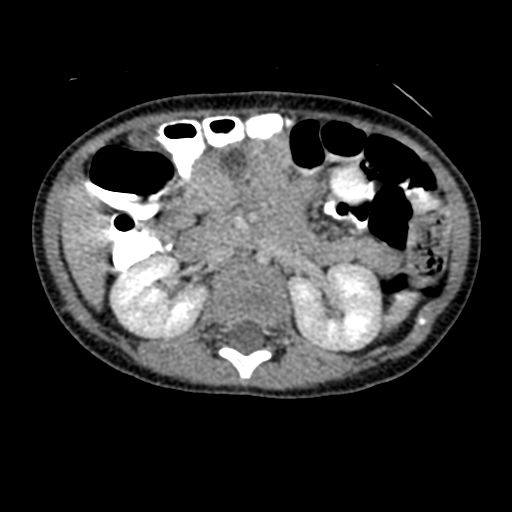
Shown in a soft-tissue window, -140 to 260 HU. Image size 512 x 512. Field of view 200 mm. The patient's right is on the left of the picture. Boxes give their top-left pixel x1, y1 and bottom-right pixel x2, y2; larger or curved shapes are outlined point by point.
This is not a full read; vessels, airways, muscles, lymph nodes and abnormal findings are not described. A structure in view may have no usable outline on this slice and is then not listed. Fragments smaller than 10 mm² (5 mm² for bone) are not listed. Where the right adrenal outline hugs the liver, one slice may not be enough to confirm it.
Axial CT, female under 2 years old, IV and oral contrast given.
Structures:
| Label | Position |
|---|---|
| Liver | outline [78, 171, 81, 171, 87, 190, 107, 217, 110, 237, 104, 272, 103, 299, 97, 310, 78, 287, 66, 261, 61, 238, 65, 197] |
| Large bowel | outline [266, 113, 283, 114, 293, 122, 268, 137, 208, 148, 193, 163, 191, 175, 176, 180, 160, 198, 161, 206, 155, 220, 173, 238, 173, 249, 169, 253, 148, 255, 117, 273, 112, 272, 109, 267, 113, 242, 109, 214, 86, 182, 86, 170, 94, 152, 111, 142, 140, 149, 155, 148, 159, 144, 157, 128, 172, 120, 200, 120, 222, 115, 248, 117]; outline [440, 209, 446, 209, 449, 212, 450, 221, 449, 250, 443, 274, 430, 287, 414, 288, 396, 297, 386, 297, 382, 291, 382, 280, 404, 264, 410, 246, 413, 219, 420, 214] |
| Right kidney | outline [154, 256, 170, 257, 177, 263, 175, 274, 160, 283, 170, 306, 191, 286, 202, 284, 207, 288, 207, 296, 193, 323, 183, 332, 165, 338, 145, 337, 125, 328, 118, 321, 109, 299, 110, 290, 121, 273] |
| Gallbladder | x1=129 y1=127 x2=156 y2=146 |
| Small bowel | outline [310, 117, 340, 119, 393, 136, 419, 152, 433, 169, 444, 203, 411, 217, 405, 255, 395, 269, 383, 275, 362, 261, 319, 264, 294, 245, 294, 225, 282, 213, 262, 215, 249, 210, 233, 216, 202, 215, 178, 237, 159, 221, 164, 196, 178, 182, 193, 177, 197, 162, 206, 153, 233, 144, 272, 138, 297, 121] |
| Duodenum | outline [205, 218, 208, 218, 210, 220, 210, 225, 217, 239, 208, 247, 201, 256, 191, 260, 182, 259, 178, 255, 178, 246, 181, 240, 192, 228]; outline [275, 216, 283, 216, 289, 220, 292, 229, 292, 235, 289, 240, 283, 242, 265, 238, 253, 240, 249, 239, 248, 237, 250, 234, 259, 226] |
| Pancreas | x1=212 y1=217 x2=243 y2=242 |
| Vertebral canal | outline [244, 321, 252, 322, 257, 325, 261, 330, 262, 334, 261, 343, 256, 349, 251, 351, 238, 350, 234, 348, 229, 341, 229, 334, 231, 328, 235, 324] |
| Left kidney | outline [337, 264, 367, 268, 376, 277, 380, 288, 379, 325, 373, 337, 356, 349, 333, 350, 309, 341, 298, 328, 292, 306, 289, 280, 293, 276, 304, 277, 316, 285, 324, 313, 332, 318, 336, 313, 330, 300, 327, 276, 329, 269] |
| Spleen | outline [416, 291, 419, 292, 421, 296, 408, 316, 394, 329, 381, 335, 380, 332, 384, 324, 386, 314, 394, 302, 400, 296] |
| Bone | outline [224, 347, 231, 348, 244, 356, 248, 356, 259, 350, 266, 350, 271, 355, 266, 360, 260, 362, 253, 369, 249, 377, 243, 378, 240, 376, 240, 373, 237, 368, 228, 359, 220, 355, 219, 351] |
| Body surface (skin) | outline [244, 90, 326, 95, 394, 114, 429, 136, 469, 185, 481, 229, 479, 262, 471, 291, 459, 316, 441, 341, 404, 374, 359, 391, 314, 398, 268, 398, 170, 389, 127, 375, 98, 359, 70, 334, 50, 305, 34, 260, 31, 223, 40, 185, 57, 157, 85, 132, 131, 106, 179, 94] |